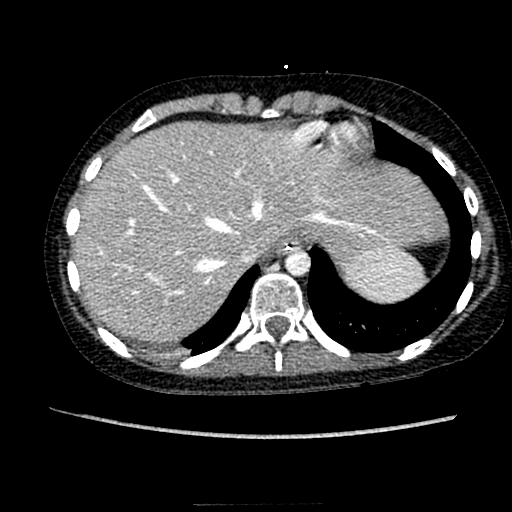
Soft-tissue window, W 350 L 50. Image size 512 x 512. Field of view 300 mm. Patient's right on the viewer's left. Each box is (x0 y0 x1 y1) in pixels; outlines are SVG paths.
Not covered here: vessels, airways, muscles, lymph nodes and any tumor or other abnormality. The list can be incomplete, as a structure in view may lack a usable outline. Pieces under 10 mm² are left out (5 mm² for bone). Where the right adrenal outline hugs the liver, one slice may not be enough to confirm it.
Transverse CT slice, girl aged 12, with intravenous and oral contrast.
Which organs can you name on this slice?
Spinal canal, right lung, left lung, heart, esophagus, left breast, liver and spleen.
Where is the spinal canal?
At (264 316 290 336).
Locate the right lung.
Outline M254 267H257L259 271L249 288L247 299L235 326L220 342L204 351L197 353L194 351L197 347L196 345L189 347L186 345V339L203 328L217 314L238 281Z; 6.6 cm².
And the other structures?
Left lung: outline M377 122L431 155L458 190L471 228L469 271L453 306L428 333L387 351H364L331 337L316 318L308 297L311 250H322L342 286L375 306H396L419 294L442 273L452 252V226L442 202L419 173L379 152L374 133Z; 39.9 cm²
Heart: (289 117 369 158); 7.2 cm²
Esophagus: (275 238 302 255); 1.3 cm²
Left breast: outline M339 75L389 82L421 96L449 118L461 141L460 146L456 148L438 142L412 127L338 95L331 83Z; 13.6 cm²
Liver: outline M186 120L270 126L283 130L291 145L299 150L321 144L349 161L397 164L416 174L427 185L447 220L448 231L439 239L370 245L337 261L320 241L312 237L284 235L239 276L218 309L197 329L167 342L124 337L100 319L80 279L76 240L82 203L101 168L126 143L158 126Z; 168.3 cm²
Spleen: outline M380 246L395 248L416 259L423 268L425 284L409 297L393 303H378L355 292L343 278V267L362 252Z; 12.3 cm²
Bones: (66 209 79 234); (67 262 79 289); (85 158 101 180); outline M99 328L106 330L117 338L124 345L129 355L123 356L111 348L101 337L99 333Z; (132 110 155 131); outline M219 346L221 347L216 352V354L205 363L192 368L182 367V363L187 359L212 350Z; (231 313 250 338); outline M268 274L288 276L298 286L303 307V314L298 323L305 330L306 337L303 340L290 338L283 342L282 337L289 329L290 321L284 315L275 314L268 317L264 322V327L273 340H260L247 349L239 351L237 345L254 327L250 313L254 286L259 279Z; (263 110 278 117); (275 352 282 370); outline M308 311H311L313 319L320 329L329 338L346 349L348 354L345 357L331 352L324 347L314 336L303 320Z; outline M424 339L429 340L430 343L422 352L408 359H400L399 357L404 353L407 346Z; (433 149 455 175); (457 283 472 312); (464 188 478 214); (471 231 480 257)
Skin surface: outline M288 72H343L395 82L434 102L467 137L510 216V299L495 334L469 357L416 377L307 393L178 395L136 387L99 371L68 336L52 301L44 269L46 223L68 167L92 133L119 106L153 86L210 74L282 75Z